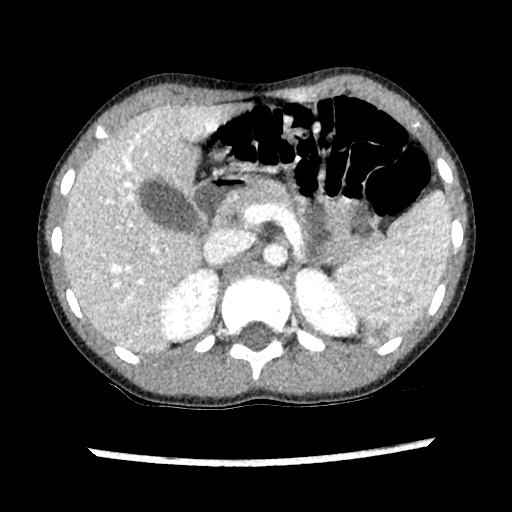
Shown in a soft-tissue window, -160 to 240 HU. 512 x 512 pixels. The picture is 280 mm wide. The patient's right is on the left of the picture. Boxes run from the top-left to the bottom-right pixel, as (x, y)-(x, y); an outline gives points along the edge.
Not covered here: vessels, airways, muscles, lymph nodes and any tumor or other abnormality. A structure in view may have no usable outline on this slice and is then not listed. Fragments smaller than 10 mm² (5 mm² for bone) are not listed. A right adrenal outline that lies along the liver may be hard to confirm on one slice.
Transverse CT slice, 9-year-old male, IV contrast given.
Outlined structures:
| Label | Position |
|---|---|
| Liver | outline (233, 103) (243, 103) (245, 107) (216, 123) (195, 140) (189, 192) (156, 174) (143, 175) (135, 186) (133, 198) (140, 213) (163, 230) (197, 240) (200, 261) (197, 267) (171, 283) (159, 298) (158, 319) (168, 347) (156, 355) (124, 347) (93, 326) (68, 276) (63, 225) (78, 172) (96, 148) (142, 112) (165, 105) |
| Gallbladder | outline (147, 176) (162, 178) (170, 182) (191, 200) (205, 223) (207, 232) (204, 236) (197, 237) (161, 227) (140, 210) (135, 198) (135, 191) (139, 181) |
| Right kidney | outline (200, 268) (213, 270) (219, 278) (219, 291) (213, 317) (208, 327) (200, 334) (184, 341) (172, 341) (166, 335) (161, 322) (160, 303) (162, 297) (173, 284) |
| Duodenum | outline (225, 175) (246, 176) (250, 179) (250, 182) (234, 189) (222, 200) (215, 217) (214, 229) (210, 231) (204, 217) (191, 197) (192, 188) (197, 183) (204, 180) |
| Large intestine | outline (342, 93) (368, 100) (390, 114) (409, 131) (411, 136) (407, 144) (419, 147) (429, 157) (431, 181) (428, 187) (410, 206) (390, 219) (380, 219) (373, 213) (366, 197) (365, 183) (376, 168) (398, 160) (402, 150) (400, 145) (357, 140) (343, 149) (317, 149) (280, 169) (241, 166) (203, 145) (203, 137) (210, 130) (256, 104) (289, 104) |
| Pancreas | outline (263, 181) (276, 182) (286, 190) (287, 199) (285, 205) (274, 202) (257, 201) (248, 205) (241, 213) (247, 224) (246, 227) (234, 229) (216, 225) (220, 207) (232, 192) (245, 186); outline (376, 231) (380, 232) (385, 237) (383, 242) (377, 248) (366, 253) (355, 255) (344, 261) (335, 261) (330, 258) (328, 251) (333, 243) (339, 240) (366, 237) |
| Spinal canal | outline (255, 321) (267, 323) (272, 326) (275, 330) (275, 335) (270, 343) (263, 349) (258, 351) (254, 351) (238, 341) (238, 332) (240, 329) (244, 325) |
| Small intestine | outline (356, 142) (400, 149) (392, 162) (372, 168) (362, 185) (377, 228) (362, 236) (331, 242) (326, 249) (330, 261) (326, 266) (302, 265) (296, 256) (301, 232) (289, 204) (285, 171) (315, 152) (346, 152) |
| Left kidney | outline (307, 268) (322, 272) (341, 291) (356, 318) (357, 325) (351, 334) (345, 336) (331, 335) (315, 328) (306, 320) (296, 299) (295, 281) (298, 272) |
| Spleen | outline (435, 190) (445, 195) (450, 210) (449, 249) (443, 275) (416, 323) (378, 347) (372, 347) (365, 342) (358, 318) (335, 282) (333, 273) (348, 260) (377, 250) (387, 239) (390, 225) |
| Bones | (51, 227)-(62, 253); (60, 169)-(74, 194); (66, 289)-(81, 317); (96, 126)-(107, 138); (114, 345)-(138, 364); (195, 335)-(214, 352); outline (248, 276) (273, 281) (281, 286) (289, 296) (290, 311) (281, 331) (262, 320) (253, 319) (234, 333) (227, 332) (228, 328) (222, 316) (222, 302) (225, 292) (233, 283); outline (274, 340) (280, 343) (282, 353) (268, 360) (262, 366) (259, 375) (256, 379) (253, 377) (252, 367) (247, 360) (235, 358) (230, 354) (230, 351) (235, 344) (241, 344) (252, 351) (259, 352) (267, 347); outline (298, 330) (304, 331) (319, 339) (323, 343) (324, 348) (320, 351) (312, 351) (306, 348) (300, 343) (298, 339); (378, 337)-(401, 354); (429, 284)-(445, 314); (437, 158)-(452, 183); (451, 220)-(463, 248) |
| Skin surface | outline (333, 67) (368, 70) (402, 88) (436, 123) (463, 167) (473, 205) (475, 245) (463, 295) (446, 327) (393, 381) (354, 401) (294, 405) (260, 400) (224, 409) (188, 409) (152, 403) (117, 387) (69, 339) (54, 313) (42, 279) (38, 258) (40, 208) (48, 180) (64, 151) (103, 104) (130, 84) (149, 76) (185, 73) (261, 83) |